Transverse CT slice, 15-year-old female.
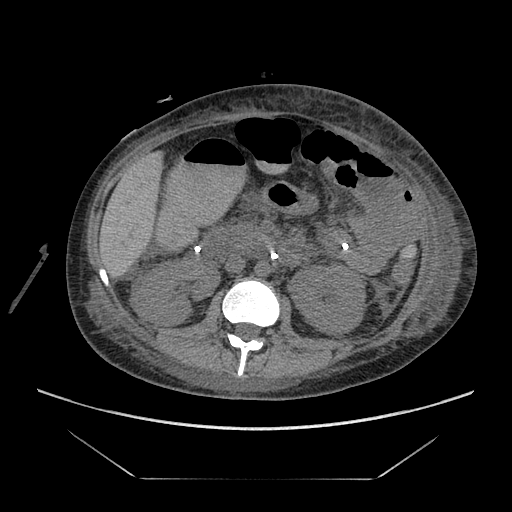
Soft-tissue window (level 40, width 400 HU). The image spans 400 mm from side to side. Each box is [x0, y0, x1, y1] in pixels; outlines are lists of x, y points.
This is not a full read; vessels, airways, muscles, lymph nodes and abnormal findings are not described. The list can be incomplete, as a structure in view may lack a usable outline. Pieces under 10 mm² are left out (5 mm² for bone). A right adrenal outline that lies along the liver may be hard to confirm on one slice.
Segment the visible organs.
| Structure | Location |
|---|---|
| Liver | outline 158,151 162,152 163,161 151,234 139,256 122,274 114,277 104,265 99,249 106,208 128,169 142,158 |
| Right kidney | outline 180,257 204,258 214,262 220,272 219,285 207,297 191,301 193,312 184,322 170,327 150,323 139,316 130,303 132,282 149,268 |
| Large intestine | outline 256,115 279,115 298,120 302,135 293,153 295,163 292,169 282,174 265,173 240,146 247,161 247,176 241,191 224,214 213,224 201,227 195,240 176,253 164,253 155,248 153,239 167,180 178,158 193,143 206,136 223,137 238,146 232,124 240,118; [391, 243, 417, 286] |
| Duodenum | outline 230,222 257,224 302,236 311,243 312,259 301,267 285,268 262,259 243,256 208,256 193,250 197,241 209,229 |
| Spinal canal | [235, 323, 259, 339] |
| Stomach | [261, 180, 319, 215] |
| Left kidney | outline 316,265 326,267 340,265 349,268 365,283 362,318 353,329 340,334 324,333 311,326 298,311 290,294 288,282 301,268 |
| Small intestine | outline 322,127 336,130 379,157 403,180 415,199 420,238 400,247 375,275 325,259 314,243 312,229 315,223 338,224 349,212 360,209 352,194 300,157 305,135 |
| Skeleton | [100, 270, 107, 282]; [223, 281, 279, 325]; outline 229,335 236,336 244,342 255,340 261,343 261,346 258,349 251,349 247,352 245,356 243,370 240,374 238,372 238,369 240,366 240,359 242,353 238,347 235,347 231,344 228,338 |
| Outer skin contour | outline 259,82 313,86 345,94 376,108 413,136 451,184 471,225 477,256 473,288 463,311 439,340 403,367 369,383 327,395 281,401 219,399 159,387 101,357 76,323 66,282 66,251 74,211 95,169 129,133 181,104 |